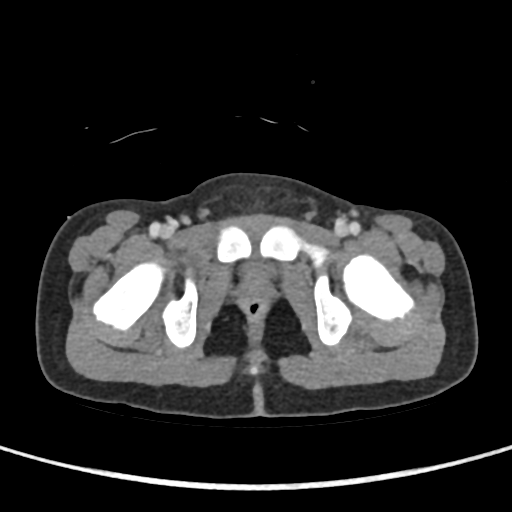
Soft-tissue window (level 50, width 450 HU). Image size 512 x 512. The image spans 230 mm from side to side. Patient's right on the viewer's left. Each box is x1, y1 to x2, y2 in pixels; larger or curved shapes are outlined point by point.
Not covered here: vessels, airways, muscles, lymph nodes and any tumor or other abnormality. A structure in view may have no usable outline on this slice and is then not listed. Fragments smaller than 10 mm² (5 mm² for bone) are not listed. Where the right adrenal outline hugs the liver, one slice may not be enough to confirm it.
Pediatric CT, axial slice, boy aged 2, contrast given.
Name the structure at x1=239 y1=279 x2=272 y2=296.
Prostate.
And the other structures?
- Right proximal femur: outline [144, 263, 157, 264, 163, 272, 157, 292, 148, 307, 125, 329, 115, 327, 99, 319, 94, 314, 95, 303, 122, 277]; about 5.5 cm² on this slice
- Urinary bladder: outline [250, 260, 263, 260, 271, 263, 276, 269, 276, 275, 272, 279, 241, 276, 239, 272, 240, 265, 243, 262]; about 1.3 cm² on this slice
- Rectum: outline [244, 298, 260, 298, 267, 302, 267, 308, 265, 312, 255, 322, 252, 322, 247, 318, 240, 306, 240, 301]; about 1.0 cm² on this slice
- Left proximal femur: outline [361, 255, 370, 256, 380, 263, 412, 300, 413, 306, 406, 310, 402, 316, 390, 320, 379, 318, 349, 298, 343, 273, 350, 261]; about 5.9 cm² on this slice
- Other bones: outline [188, 279, 193, 283, 197, 294, 195, 335, 189, 345, 178, 347, 171, 341, 166, 333, 163, 313, 167, 305, 172, 300, 177, 301, 182, 298, 185, 293, 186, 281]; outline [230, 227, 236, 227, 240, 229, 247, 236, 251, 250, 249, 255, 246, 257, 239, 257, 232, 261, 221, 261, 218, 258, 218, 245, 220, 242, 220, 237, 222, 231]; outline [273, 227, 285, 227, 291, 230, 302, 243, 324, 250, 325, 254, 321, 263, 319, 265, 316, 265, 315, 259, 302, 247, 297, 251, 295, 257, 291, 260, 282, 260, 272, 256, 262, 255, 260, 251, 262, 238]; outline [324, 275, 327, 277, 329, 292, 345, 305, 351, 316, 351, 320, 345, 333, 339, 341, 333, 345, 325, 344, 320, 339, 317, 328, 317, 311, 314, 289, 319, 277]
- Outer skin contour: outline [232, 173, 292, 178, 352, 202, 410, 210, 441, 224, 461, 251, 473, 291, 477, 352, 468, 373, 451, 388, 414, 403, 330, 416, 284, 419, 208, 419, 161, 414, 90, 401, 54, 386, 45, 376, 38, 359, 35, 312, 44, 259, 64, 222, 82, 208, 98, 202, 170, 198, 207, 180]